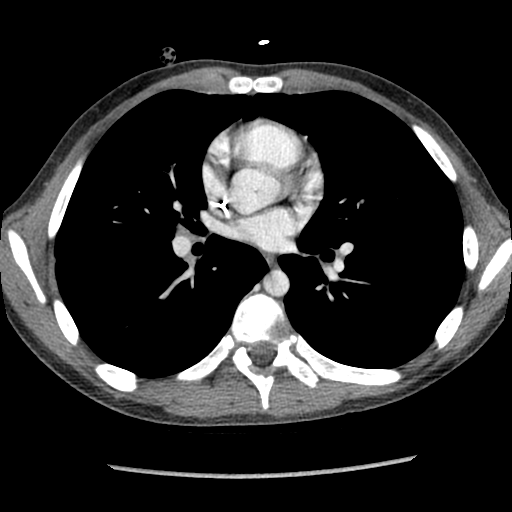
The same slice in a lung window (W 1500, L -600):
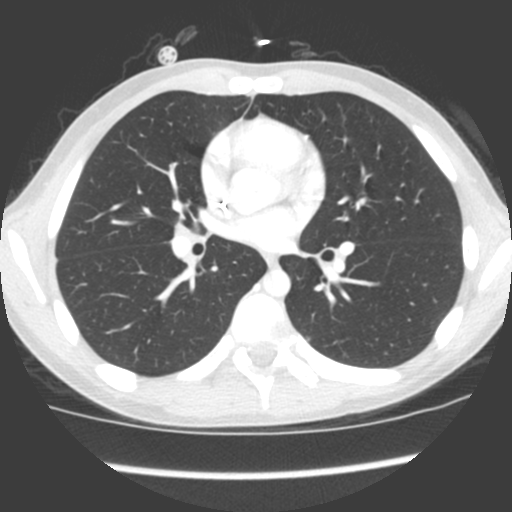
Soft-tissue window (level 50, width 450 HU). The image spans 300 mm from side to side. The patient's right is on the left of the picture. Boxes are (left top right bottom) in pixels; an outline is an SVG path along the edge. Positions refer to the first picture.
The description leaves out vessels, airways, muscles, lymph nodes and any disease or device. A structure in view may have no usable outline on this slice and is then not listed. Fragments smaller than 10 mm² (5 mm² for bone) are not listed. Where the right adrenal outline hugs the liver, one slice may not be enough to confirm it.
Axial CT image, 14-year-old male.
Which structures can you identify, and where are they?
[{"structure": "spinal canal", "location": ["(248 343 275 364)"]},
{"structure": "right lung", "location": ["outline M168 90H187L208 96L243 94L254 99V117H240L233 121L219 131L205 149L201 161V184L207 204L193 218L195 224L203 225L205 232L200 234L185 226L181 221L187 205L178 199L171 202V207L179 214L170 240L171 249L186 267L157 298L165 301L185 280L191 290L194 288L196 266L202 255L193 253L192 248L197 243L204 244L213 234L254 248L265 261L267 270L239 300L229 326L206 355L180 371L146 377L109 363L85 341L58 287L54 249L80 174L96 145L130 110Z with a hole M171 163L176 164V190L165 173Z"]},
{"structure": "left lung", "location": ["outline M317 92L355 94L400 120L451 183L461 212L463 277L457 298L427 346L393 367H359L328 357L296 330L286 311L284 298L290 290V278L280 265V257L286 254L302 258L311 256L317 261L326 281L314 289L317 292L322 290L331 304L336 300L330 290L331 284L372 285L371 281L341 275L346 267V257L354 250L351 241L329 247L333 253L329 261L321 257V252L307 253L298 246L302 231L324 198L326 178L322 161L306 133L261 113L256 104L257 94L293 96Z with a hole M361 197L366 202L357 210L355 203Z"]},
{"structure": "heart", "location": ["outline M256 117L282 124L302 137L315 152L323 176V194L317 207L293 243L279 252L242 243L223 233L211 218L202 179L204 158L212 141L235 122Z"]},
{"structure": "esophagus", "location": ["(267 254 276 267)"]},
{"structure": "skeleton", "location": ["outline M10 231L17 234L25 246L31 270L45 298L43 302L38 299L30 281L23 270L17 264L13 256L8 236V233Z", "outline M80 162L81 165L79 174L73 186L59 226L56 231L52 235H50L48 233V224L57 197L67 177L76 165Z", "outline M57 301L64 306L77 329V337L75 343H71L66 338L58 324L54 310V305Z", "(96 364 135 391)", "outline M228 335L231 337L234 344L228 350L226 356L211 371L195 379H181L179 377L180 373L196 365L209 356L222 339Z", "(230 77 281 92)", "(232 294 282 342)", "outline M240 347H243L245 349V352L251 361L248 368L252 373L256 375H261L265 378L271 376L273 379L272 385L268 393V406L266 408H264L262 405L260 392L255 384L238 369L233 359V356L237 349Z", "outline M293 335L296 337L300 336L313 350L334 362L354 368L391 370L398 375V378L386 384L365 385L326 378L313 369L312 371L317 380L312 387L294 375L287 365L275 366L273 364L278 353L277 348L279 344L289 340L290 336Z with a hole M296 340V349L308 361L309 366L290 353L288 347Z", "outline M415 126L425 131L445 154L455 172L456 175L454 179L450 178L443 171L430 154L417 135L414 129Z", "outline M456 308H460L462 312L459 325L450 340L444 346L440 347L436 337V332L445 318Z", "(463 228 478 268)", "outline M507 240L510 241L511 246L510 255L507 261L490 282L483 289H481L479 287V284L487 265L499 247Z"]},
{"structure": "outer skin contour", "location": ["outline M197 59L248 64L330 62L360 68L409 91L450 126L510 214V299L499 325L478 350L420 391L374 409L281 425L188 427L143 421L113 411L73 388L28 348L12 326L1 298V215L29 184L69 127L100 98L159 64L174 67L185 60Z"]}]